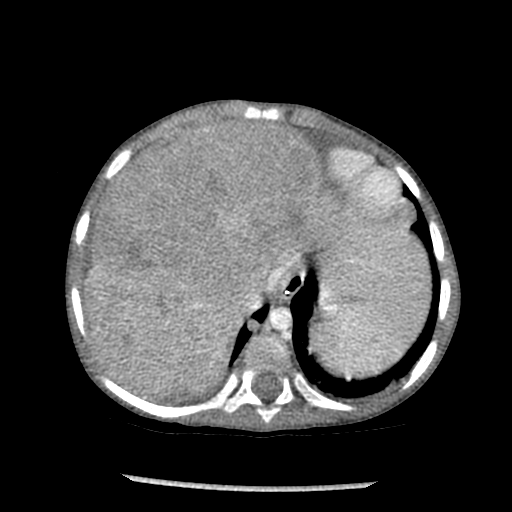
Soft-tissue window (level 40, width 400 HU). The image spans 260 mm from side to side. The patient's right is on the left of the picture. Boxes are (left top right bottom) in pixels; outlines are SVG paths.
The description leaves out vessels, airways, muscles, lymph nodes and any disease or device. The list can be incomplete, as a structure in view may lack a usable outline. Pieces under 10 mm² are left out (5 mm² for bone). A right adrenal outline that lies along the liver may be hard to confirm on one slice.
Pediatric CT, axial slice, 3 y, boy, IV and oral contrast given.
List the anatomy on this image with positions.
[{"structure": "liver", "location": ["outline M236 121L278 123L297 130L309 144L327 183L360 212L378 215L402 204L409 210L411 217L407 232L422 246L431 269L427 313L418 334L398 357L389 324L380 314L354 306L347 296L320 300L318 264L312 256L304 255L277 279L242 319L223 379L217 388L188 401H153L109 375L90 344L83 296L84 262L90 229L108 187L139 150L178 132Z"], "area": "area 155.7 cm²"},
{"structure": "right lung", "location": ["(231 325 251 360)", "(252 304 269 322)"], "area": "area 1.4 cm²"},
{"structure": "vertebral canal", "location": ["outline M260 372H272L276 374L281 380V391L277 396L271 400H263L256 395L252 390V380L255 375Z"]},
{"structure": "esophagus", "location": ["outline M300 265L303 266L305 269V278L303 285L296 291L287 303H281L276 301L273 296V291L275 287L290 270Z"], "area": "area 2.0 cm²"},
{"structure": "left lung", "location": ["outline M405 189L414 196L427 222L431 253L439 273V301L433 333L423 352L402 377L393 379L379 391L362 397L335 396L311 383L296 358L292 343L294 321L290 302L304 284L308 273L313 271L317 281V296L307 321L305 348L315 362L334 378L346 382L366 380L381 375L398 363L426 324L433 292L430 254L412 229L417 219L416 206L403 193Z"], "area": "area 13.1 cm²"},
{"structure": "spleen", "location": ["outline M349 309L369 312L382 323L387 333L388 359L373 373L354 377L340 375L327 367L312 347L310 329L318 317Z"], "area": "area 11.2 cm²"},
{"structure": "heart", "location": ["outline M331 143H342L367 152L373 156L379 166L394 176L397 182V192L393 203L388 208L380 213H369L335 186L322 155L323 150Z"], "area": "area 8.9 cm²"},
{"structure": "bone", "location": ["(72 289 83 333)", "(76 213 89 243)", "(106 151 129 177)", "outline M106 380H109L132 395L156 405L175 408L195 406L199 409L189 414L172 417H163L160 415L152 414L121 398L106 385Z", "outline M233 374L237 381L221 405L216 407H202L207 406L217 398Z", "outline M249 362H251L254 366L251 369L253 375L251 378L250 390L260 402L258 404L248 402L241 403L232 411H229L225 409V407L228 401L233 398L240 390L243 382L242 377L244 373L249 371L252 367L249 364Z", "(246 107 259 117)", "(258 408 278 421)", "(262 109 278 118)", "(277 380 291 404)", "outline M297 374L300 375L304 382L318 394L337 403L347 406L348 408L334 409L313 404L297 388L294 382Z", "(396 167 418 196)", "outline M432 343L435 344V352L431 361L425 370L412 383L407 387H404L411 378L412 372L416 365L429 345Z", "(430 223 443 259)", "(439 281 450 318)"]},
{"structure": "body surface (skin)", "location": ["outline M224 99L304 105L360 128L407 162L439 215L458 276L459 311L455 327L429 377L410 396L376 417L335 427L267 432L155 421L129 411L107 396L89 377L78 357L66 313L65 269L74 222L90 186L116 148L142 128L182 108Z"]}]